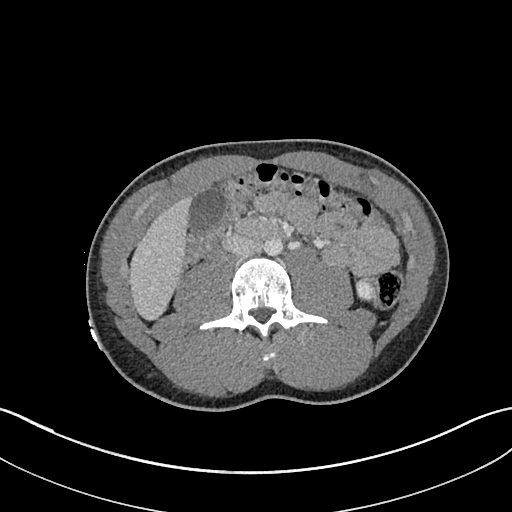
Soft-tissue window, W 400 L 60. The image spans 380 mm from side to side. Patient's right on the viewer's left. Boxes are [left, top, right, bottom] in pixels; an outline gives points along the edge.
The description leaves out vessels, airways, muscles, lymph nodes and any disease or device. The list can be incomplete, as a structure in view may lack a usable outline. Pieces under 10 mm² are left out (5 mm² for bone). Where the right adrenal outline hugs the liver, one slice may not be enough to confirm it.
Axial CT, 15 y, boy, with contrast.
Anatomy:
[{"structure": "liver", "location": ["outline 187,196 190,196 190,200 185,213 184,249 179,275 163,312 153,319 146,319 138,312 132,298 132,258 159,214"]},
{"structure": "large intestine", "location": ["outline 265,161 321,178 336,187 366,197 389,226 360,221 344,210 322,213 318,202 311,196 295,197 279,189 263,190 252,197 247,209 226,229 220,241 185,270 182,265 187,233 195,237 203,236 217,228 228,213 228,198 217,185 218,182 243,174", "[374, 270, 403, 311]"]},
{"structure": "gallbladder", "location": ["[186, 186, 227, 235]"]},
{"structure": "duodenum", "location": ["[235, 218, 284, 239]"]},
{"structure": "small intestine", "location": ["outline 269,191 280,191 295,199 311,198 320,215 346,212 362,224 388,228 399,240 400,262 372,275 357,277 345,266 325,262 321,256 328,239 325,236 319,233 302,234 282,217 254,209 254,197"]},
{"structure": "left kidney", "location": ["[355, 278, 375, 301]"]},
{"structure": "bones", "location": ["outline 254,258 264,258 279,264 289,278 294,306 304,313 319,316 327,321 300,322 288,328 273,322 268,326 265,335 258,327 251,324 241,330 227,326 201,329 200,326 206,322 223,318 231,313 233,307 231,284 234,276 244,263 with a hole 267,305 273,307 276,312 264,324 248,314 248,310 253,307", "[264, 353, 273, 359]"]},
{"structure": "skin surface", "location": ["outline 295,138 339,142 370,152 403,173 430,203 445,235 449,271 443,303 428,336 407,366 388,382 364,395 338,403 314,404 274,398 226,411 202,411 179,407 142,391 117,371 90,329 86,268 92,241 106,212 137,176 179,152 224,142"]}]